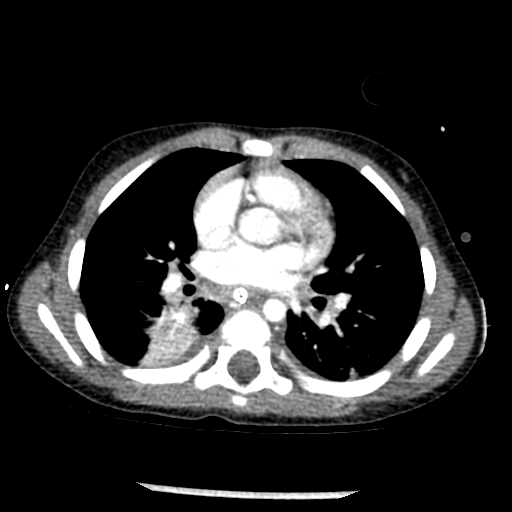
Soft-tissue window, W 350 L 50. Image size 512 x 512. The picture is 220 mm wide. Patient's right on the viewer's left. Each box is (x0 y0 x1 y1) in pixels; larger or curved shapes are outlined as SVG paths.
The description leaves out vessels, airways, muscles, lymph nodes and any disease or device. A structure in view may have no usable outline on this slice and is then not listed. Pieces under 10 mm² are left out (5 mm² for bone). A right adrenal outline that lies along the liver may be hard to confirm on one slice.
Pediatric CT, axial slice, 3 y, male, contrast-enhanced.
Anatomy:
- Spinal canal: outline M238 352H248L252 354L257 361V370L254 375L249 378H236L232 375L229 370V361L231 357Z
- Right lung: outline M192 148L236 154L240 159L212 173L195 194L191 206L195 247L191 252L185 257L175 254L165 259L143 249L145 255L141 258L163 264L165 276L153 292L158 300V312L150 313L139 308L137 310L143 318L126 330L141 335L145 340L141 353L132 363H126L102 344L90 321L82 297L86 244L100 217L147 170L176 152Z; (202 303 221 330)
- Left lung: outline M295 160H326L352 168L398 212L411 231L419 254L423 286L417 313L407 335L384 360H373L374 352L370 347L363 355L354 350L356 342L348 335L360 325L344 316L353 294L349 291L326 293L314 288L318 278L332 268L330 257L338 239V219L329 196L289 165Z with a hole M362 251L366 254L354 273L345 274L343 266Z
- Heart: outline M262 167L284 168L301 177L321 194L333 215L334 236L326 258L311 271L285 281H255L227 271L206 252L196 233L195 215L204 199L232 178Z
- Thymus: outline M254 159H264L276 163L251 167L232 175L208 193L194 208L196 199L200 192L206 183L213 176L236 164Z
- Esophagus: outline M233 285L249 286L255 293L254 300L248 305H234L227 302L224 298V293L230 286Z
- Skeleton: outline M40 304H43L51 313L62 335L81 361L79 365L71 359L61 343L41 320L38 312V307Z; outline M80 240H82L84 243V249L79 279L75 288L73 289L68 279V263L72 249L75 244Z; outline M76 314H81L89 324L99 346L100 353L103 359L102 361L96 358L86 348L81 340L75 326Z; outline M150 160L151 162L104 209L100 211L99 208L101 203L108 192L127 174L144 162Z; outline M206 346L209 352L208 357L187 379L181 382L155 384L142 383L124 374V371L127 369L168 368L184 364L194 358Z; outline M243 310L257 314L265 322L270 335L263 345L270 350L269 361L272 369L279 376L291 382V388L285 394H280L267 387L243 393L221 384H213L203 389L196 386L197 375L208 370L217 361L219 347L230 345L222 337V325L238 311Z with a hole M242 348L250 350L257 357L260 365V373L245 388L240 387L226 369L230 356Z; (232 396 245 405); (244 140 272 155); outline M383 371L389 372V376L381 385L368 393L351 397H342L326 393L312 392L304 386L305 382L300 377L301 375L322 381L341 383L362 380Z; outline M365 166H368L388 185L399 200L403 208V213L397 209L384 194L362 173L361 171Z; outline M424 318L429 320V328L427 334L417 351L409 359L404 360L403 347L415 326L420 320Z; outline M448 334H451L453 336L450 348L429 370L420 374L419 370L421 366L441 340Z; (421 248 436 293)
- Outer skin contour: outline M199 121L344 130L367 137L404 159L424 182L456 236L483 302L485 340L468 373L437 399L382 421L339 427H254L216 420H179L118 411L82 397L39 367L22 349L13 333L7 314V300L16 278L55 221L79 175L102 147L124 134L153 126Z